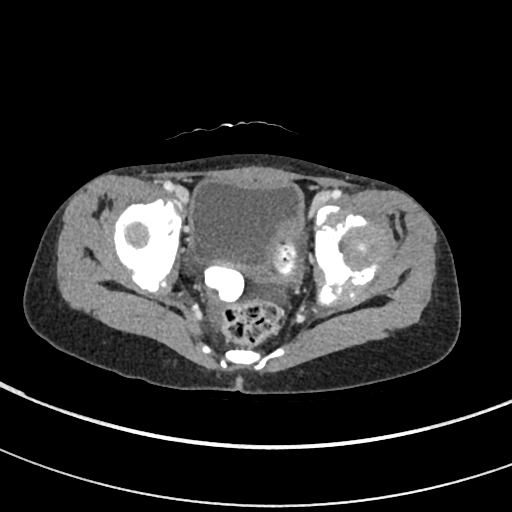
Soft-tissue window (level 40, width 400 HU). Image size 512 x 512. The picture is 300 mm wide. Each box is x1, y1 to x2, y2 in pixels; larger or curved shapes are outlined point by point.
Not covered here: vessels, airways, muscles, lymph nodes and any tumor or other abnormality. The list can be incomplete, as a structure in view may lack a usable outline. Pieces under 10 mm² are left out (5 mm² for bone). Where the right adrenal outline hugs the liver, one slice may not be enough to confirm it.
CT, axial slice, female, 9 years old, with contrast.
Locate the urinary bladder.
Outline [209, 178, 250, 185, 294, 182, 300, 188, 304, 199, 303, 214, 286, 227, 266, 263, 258, 266, 204, 263, 193, 256, 189, 239, 190, 199, 195, 186].
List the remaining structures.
Small intestine: x1=204 y1=266 x2=244 y2=301
Rectum: x1=220 y1=299 x2=282 y2=347
Large intestine: x1=272 y1=231 x2=297 y2=277
Bones: outline [158, 200, 173, 206, 181, 224, 171, 267, 157, 288, 151, 291, 135, 282, 132, 270, 118, 256, 114, 235, 118, 219, 129, 207]; outline [232, 350, 247, 350, 254, 352, 260, 359, 272, 355, 278, 350, 281, 353, 279, 355, 272, 356, 267, 361, 265, 360, 263, 365, 259, 367, 256, 362, 237, 363, 229, 359, 227, 354]; outline [325, 206, 333, 206, 335, 210, 325, 217, 322, 224, 324, 226, 334, 228, 343, 224, 349, 216, 359, 216, 363, 219, 363, 224, 349, 227, 345, 231, 338, 241, 337, 248, 344, 263, 352, 271, 358, 272, 366, 268, 373, 268, 374, 270, 372, 277, 364, 283, 356, 284, 347, 279, 339, 286, 334, 285, 332, 287, 334, 298, 327, 303, 320, 299, 320, 293, 325, 284, 326, 277, 316, 258, 316, 234, 321, 227, 316, 219, 319, 210]
Skin surface: outline [239, 153, 298, 158, 386, 182, 411, 196, 438, 224, 453, 257, 461, 319, 457, 338, 449, 352, 422, 371, 383, 383, 329, 393, 254, 396, 170, 389, 123, 377, 59, 351, 33, 330, 24, 312, 26, 280, 49, 221, 69, 196, 96, 176, 117, 168]